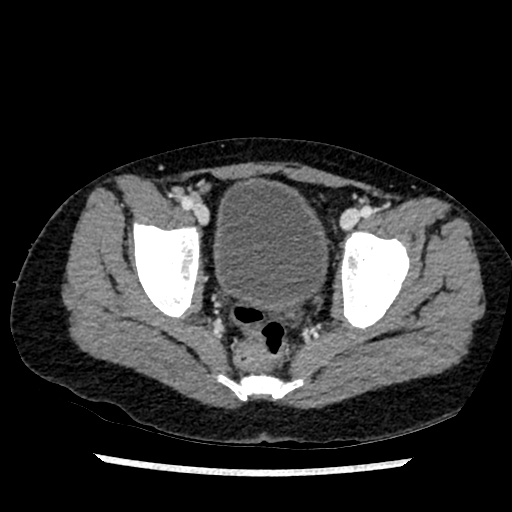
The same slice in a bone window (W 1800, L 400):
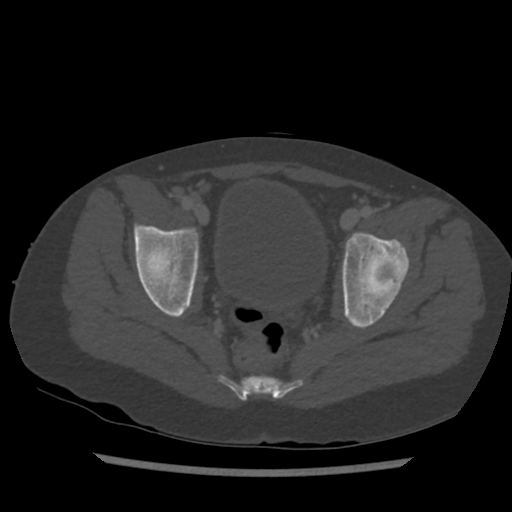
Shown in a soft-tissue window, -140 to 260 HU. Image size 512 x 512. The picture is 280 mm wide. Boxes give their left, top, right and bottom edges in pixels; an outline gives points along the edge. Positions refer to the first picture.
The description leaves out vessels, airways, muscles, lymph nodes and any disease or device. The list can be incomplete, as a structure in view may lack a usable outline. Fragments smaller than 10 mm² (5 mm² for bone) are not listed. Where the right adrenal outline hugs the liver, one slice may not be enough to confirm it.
Transverse CT slice, 9 y, male, IV contrast given.
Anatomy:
Urinary bladder at outline (250, 178) (274, 180) (294, 189) (309, 205) (323, 231) (327, 268) (322, 284) (312, 297) (295, 305) (256, 305) (229, 294) (218, 280) (215, 233) (220, 204) (236, 182). The large intestine is at outline (236, 301) (274, 310) (295, 306) (304, 308) (305, 313) (300, 322) (287, 332) (285, 360) (281, 365) (273, 359) (264, 344) (256, 336) (244, 335) (236, 326) (231, 317) (232, 306). Rectum: left=232, top=337, right=275, bottom=373. Bones at outline (134, 224) (152, 225) (163, 230) (195, 228) (198, 236) (196, 279) (190, 305) (178, 317) (160, 310) (148, 297) (139, 280) (135, 264); outline (219, 375) (224, 376) (238, 385) (241, 384) (241, 381) (244, 378) (252, 375) (272, 377) (284, 384) (299, 379) (303, 383) (300, 386) (295, 387) (287, 392) (280, 398) (274, 398) (270, 393) (251, 393) (247, 396) (245, 400) (242, 400) (227, 385) (218, 380); outline (355, 232) (372, 234) (382, 239) (396, 239) (405, 248) (409, 260) (407, 272) (394, 299) (380, 318) (364, 328) (352, 325) (343, 313) (342, 262) (346, 242). The skin surface is at outline (248, 137) (322, 142) (383, 160) (451, 195) (481, 220) (510, 251) (510, 298) (497, 338) (479, 379) (451, 416) (411, 433) (369, 443) (213, 445) (165, 435) (111, 405) (74, 395) (43, 379) (26, 364) (12, 330) (12, 297) (30, 247) (57, 208) (92, 180) (129, 162) (204, 142).